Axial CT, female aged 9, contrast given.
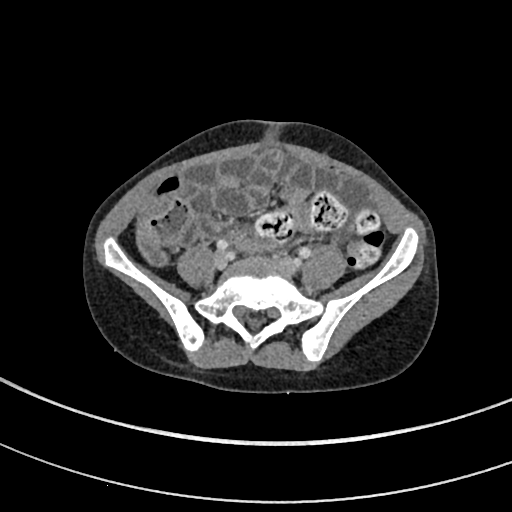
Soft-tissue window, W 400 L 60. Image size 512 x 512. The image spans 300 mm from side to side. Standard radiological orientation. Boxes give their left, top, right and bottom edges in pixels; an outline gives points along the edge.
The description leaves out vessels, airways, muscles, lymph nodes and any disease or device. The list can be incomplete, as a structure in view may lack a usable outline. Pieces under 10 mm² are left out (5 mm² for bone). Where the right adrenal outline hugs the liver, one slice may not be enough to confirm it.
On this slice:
- Small bowel: outline (265, 147) (279, 148) (320, 168) (358, 178) (369, 187) (377, 206) (361, 207) (351, 218) (351, 237) (344, 244) (337, 245) (331, 236) (346, 224) (351, 212) (330, 189) (316, 189) (292, 204) (281, 198) (280, 186) (275, 184) (267, 205) (243, 217) (273, 249) (244, 253) (224, 238) (215, 241) (199, 238) (187, 246) (180, 245) (178, 238) (192, 214) (182, 192) (181, 171) (200, 162) (246, 158)
- Large bowel: outline (170, 175) (176, 175) (179, 178) (180, 196) (189, 211) (189, 216) (173, 243) (168, 263) (163, 266) (154, 266) (140, 253) (134, 238) (134, 226) (138, 211) (150, 192) (161, 180); outline (322, 190) (330, 192) (348, 211) (346, 220) (336, 229) (326, 233) (298, 232) (287, 242) (281, 244) (272, 242) (256, 231) (255, 221) (260, 215) (282, 206) (297, 206); left=345, top=209, right=385, bottom=269
- Bone: outline (109, 238) (113, 239) (126, 258) (139, 271) (165, 292) (183, 303) (190, 316) (203, 333) (203, 340) (197, 349) (189, 350) (184, 346) (167, 308) (147, 285) (106, 264) (104, 244); outline (242, 276) (258, 279) (278, 276) (291, 284) (305, 298) (320, 303) (323, 309) (317, 315) (297, 323) (286, 324) (281, 331) (273, 333) (252, 347) (250, 342) (233, 328) (222, 321) (214, 323) (195, 306) (199, 301) (211, 296) (228, 279) with a hole (237, 304) (254, 309) (274, 305) (280, 310) (281, 317) (252, 337) (231, 312); outline (408, 228) (411, 228) (417, 235) (416, 249) (411, 261) (399, 273) (363, 294) (341, 317) (321, 357) (316, 361) (308, 359) (302, 347) (304, 333) (322, 318) (330, 300) (351, 295) (379, 273) (396, 250)
- Body surface (skin): outline (246, 119) (303, 122) (343, 136) (372, 158) (427, 217) (435, 240) (439, 286) (437, 313) (423, 349) (396, 376) (347, 391) (233, 393) (145, 369) (116, 351) (96, 325) (84, 289) (83, 253) (88, 226) (97, 209) (125, 181) (174, 146) (208, 128)